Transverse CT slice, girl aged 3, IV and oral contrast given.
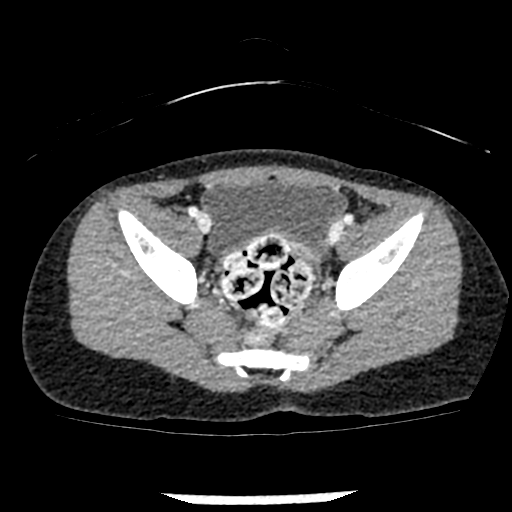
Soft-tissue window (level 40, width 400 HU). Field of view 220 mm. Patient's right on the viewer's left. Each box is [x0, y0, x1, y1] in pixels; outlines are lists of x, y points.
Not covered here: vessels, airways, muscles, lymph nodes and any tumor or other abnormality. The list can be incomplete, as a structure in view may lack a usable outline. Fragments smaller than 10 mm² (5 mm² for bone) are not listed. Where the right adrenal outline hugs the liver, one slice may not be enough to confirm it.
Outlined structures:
Bladder at outline 271,181 336,190 346,196 348,202 343,214 326,229 331,255 327,260 319,260 304,246 279,233 262,235 220,257 206,250 212,219 201,207 202,192 220,185 244,187. Rectum at outline 269,234 285,237 303,253 313,270 315,284 285,334 271,343 257,343 249,341 240,328 224,297 219,274 224,258. Bone: outline 122,211 131,214 164,245 191,264 197,281 192,303 181,303 173,299 142,269 132,253 120,225 119,214; outline 244,350 271,350 296,356 304,356 307,358 308,362 304,369 292,370 286,379 282,379 284,371 281,368 245,366 243,368 245,374 240,375 233,366 225,365 219,361 219,356 222,353 240,352; outline 417,215 422,218 420,230 395,272 379,289 357,306 350,309 340,308 336,301 336,283 343,269 374,249. The body surface (skin) is at outline 244,148 310,152 394,174 435,192 472,224 505,278 510,300 485,367 465,396 440,407 385,417 325,418 277,413 244,422 207,423 100,416 65,407 41,390 24,358 22,318 37,261 63,219 89,194 120,176 189,156.